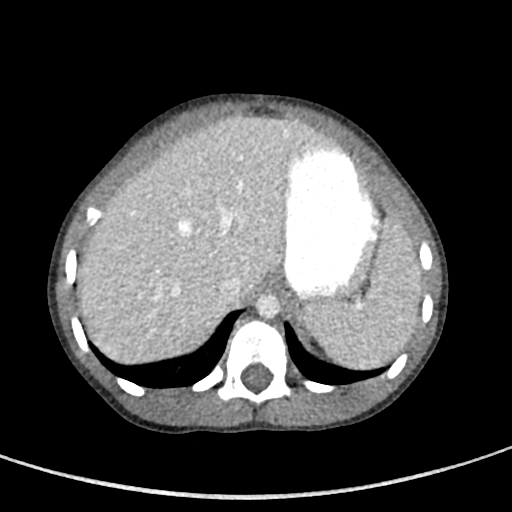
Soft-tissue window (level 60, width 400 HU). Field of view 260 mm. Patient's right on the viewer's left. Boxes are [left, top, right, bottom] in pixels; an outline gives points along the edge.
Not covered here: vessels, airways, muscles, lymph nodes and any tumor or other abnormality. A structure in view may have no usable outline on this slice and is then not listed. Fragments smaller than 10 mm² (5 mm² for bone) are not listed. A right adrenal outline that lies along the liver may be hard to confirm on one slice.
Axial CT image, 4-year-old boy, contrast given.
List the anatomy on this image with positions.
[{"structure": "liver", "location": ["outline 238,115 293,118 336,141 301,142 289,154 281,255 277,267 240,303 229,307 206,338 194,348 146,362 130,363 109,357 90,337 79,304 84,252 100,214 120,187 165,146 210,122"]},
{"structure": "right lung", "location": ["outline 228,322 230,324 229,330 225,340 225,345 219,358 205,375 200,379 186,385 173,385 169,387 152,387 148,385 141,385 114,372 104,361 107,361 119,370 147,376 178,374 183,371 189,372 200,366 210,355 220,341 222,336 221,332"]},
{"structure": "vertebral canal", "location": ["outline 253,363 259,363 264,365 270,371 272,377 270,383 262,391 257,393 248,389 240,379 241,373 244,368"]},
{"structure": "stomach", "location": ["outline 318,141 338,146 357,159 381,210 379,234 367,277 361,290 350,299 304,300 289,289 284,279 288,163 297,146"]},
{"structure": "left lung", "location": ["outline 287,330 291,331 303,352 317,368 329,374 346,374 351,379 345,383 323,383 321,381 311,379 300,369 292,358 292,354 288,346 288,339 286,336"]},
{"structure": "spleen", "location": ["outline 388,214 404,225 419,258 422,275 419,320 408,345 392,360 374,368 345,367 328,355 301,322 298,312 307,302 329,298 351,300 362,291 374,260 382,223"]},
{"structure": "bone", "location": ["[65, 250, 76, 283]", "[72, 317, 87, 351]", "[87, 207, 100, 225]", "[117, 378, 143, 395]", "[193, 366, 222, 391]", "outline 253,321 274,328 281,336 286,357 284,382 289,389 289,394 259,402 241,396 225,400 219,396 218,391 226,382 228,373 226,364 231,341 242,326 with a hole 252,361 260,361 274,375 268,387 257,395 249,391 240,380 241,371", "[305, 381, 332, 392]", "[387, 354, 406, 378]", "[420, 243, 432, 269]", "[422, 295, 432, 322]"]},
{"structure": "body surface (skin)", "location": ["outline 221,92 298,96 345,115 384,150 421,200 439,234 448,284 447,308 439,339 409,386 384,409 362,421 307,432 168,434 152,431 117,413 77,371 58,339 48,307 48,270 58,230 70,206 93,176 142,125 180,102"]}]